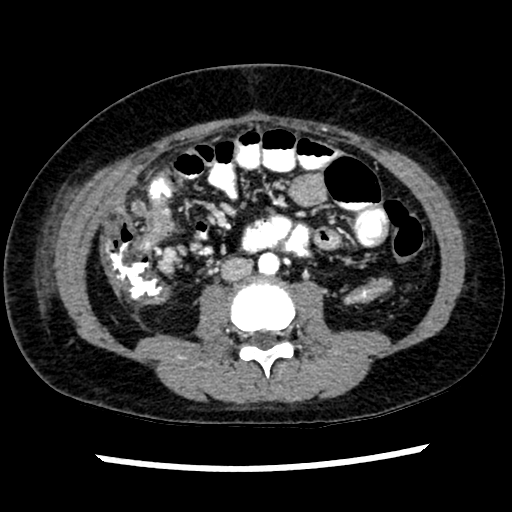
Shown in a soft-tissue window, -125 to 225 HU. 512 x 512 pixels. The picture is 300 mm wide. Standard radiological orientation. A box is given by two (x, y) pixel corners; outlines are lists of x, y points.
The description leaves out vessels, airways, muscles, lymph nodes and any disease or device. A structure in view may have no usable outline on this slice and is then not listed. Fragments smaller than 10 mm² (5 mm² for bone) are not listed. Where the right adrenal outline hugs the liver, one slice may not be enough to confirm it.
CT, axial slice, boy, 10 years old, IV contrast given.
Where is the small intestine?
Outline (270, 127) (292, 130) (299, 137) (314, 138) (363, 160) (380, 181) (382, 200) (379, 204) (389, 223) (387, 238) (375, 247) (363, 247) (351, 230) (356, 216) (354, 211) (343, 209) (330, 199) (308, 208) (295, 203) (287, 189) (295, 174) (306, 171) (299, 165) (288, 172) (271, 171) (261, 164) (250, 171) (238, 166) (239, 198) (236, 202) (207, 181) (211, 168) (207, 165) (201, 175) (186, 178) (172, 198) (172, 234) (151, 247) (134, 247) (145, 224) (140, 216) (130, 211) (130, 203) (134, 199) (148, 203) (146, 185) (158, 169) (178, 152) (197, 142) (234, 137) (246, 128) (265, 130); (192, 218)-(210, 241); (239, 213)-(293, 255); (314, 225)-(343, 251).
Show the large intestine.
Outline (125, 211) (129, 213) (138, 232) (132, 247) (137, 251) (147, 250) (150, 253) (154, 270) (173, 290) (169, 300) (161, 305) (140, 308) (129, 306) (106, 262) (103, 251) (104, 226) (107, 221); (274, 218)-(314, 259); (342, 276)-(394, 306); (382, 197)-(425, 264).
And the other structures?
Bones: (231, 283)-(294, 331); outline (286, 342) (291, 345) (293, 354) (291, 357) (288, 358) (281, 356) (277, 357) (269, 367) (268, 376) (266, 375) (262, 365) (257, 360) (243, 360) (239, 354) (241, 349) (246, 346) (254, 346) (258, 349) (265, 351) (272, 348) (275, 345)
Skin surface: outline (252, 63) (319, 68) (367, 84) (408, 107) (449, 145) (481, 192) (501, 249) (505, 293) (501, 318) (491, 345) (474, 369) (444, 392) (391, 413) (346, 423) (258, 427) (173, 425) (103, 411) (59, 393) (40, 378) (23, 356) (1, 297) (1, 254) (26, 191) (46, 162) (79, 128) (124, 96) (175, 74)